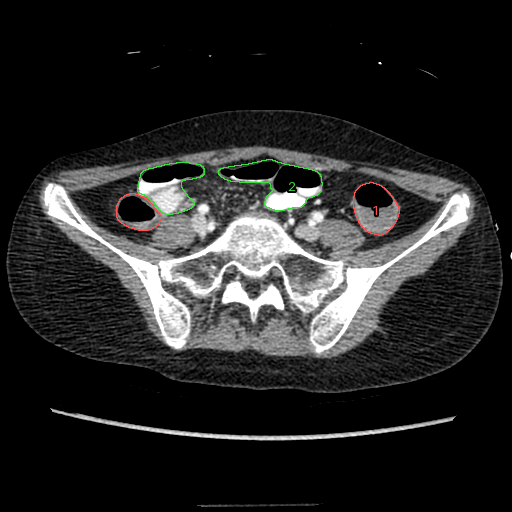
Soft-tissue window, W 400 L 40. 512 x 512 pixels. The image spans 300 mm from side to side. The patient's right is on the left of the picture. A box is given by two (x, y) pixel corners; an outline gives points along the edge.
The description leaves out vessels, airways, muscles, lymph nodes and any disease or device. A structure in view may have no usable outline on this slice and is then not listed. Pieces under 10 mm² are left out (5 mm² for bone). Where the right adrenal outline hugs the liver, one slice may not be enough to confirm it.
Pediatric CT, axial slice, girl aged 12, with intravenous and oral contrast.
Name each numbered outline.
1: large intestine
2: small intestine
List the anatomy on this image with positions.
The small intestine is at (137, 162)-(204, 214); outline (266, 159) (317, 171) (321, 176) (321, 191) (317, 195) (309, 197) (301, 207) (274, 210) (264, 205) (266, 196) (272, 190) (268, 182) (230, 181) (218, 174) (218, 170) (223, 167). Large intestine at (116, 193)-(161, 230); (353, 182)-(399, 235). Bones at outline (49, 184) (64, 190) (81, 219) (104, 241) (152, 265) (189, 256) (212, 246) (226, 235) (233, 222) (250, 217) (275, 222) (292, 241) (317, 258) (341, 261) (343, 278) (329, 293) (321, 298) (318, 296) (318, 304) (314, 306) (290, 296) (284, 275) (276, 265) (255, 276) (244, 273) (233, 264) (223, 272) (219, 283) (203, 294) (195, 294) (181, 279) (166, 279) (158, 266) (161, 287) (189, 313) (185, 342) (175, 347) (162, 334) (150, 297) (133, 268) (99, 240) (48, 213) (44, 192); outline (236, 282) (240, 284) (241, 288) (246, 293) (247, 297) (252, 301) (257, 299) (270, 286) (273, 286) (278, 291) (283, 304) (283, 308) (279, 309) (272, 303) (263, 303) (257, 308) (256, 313) (252, 313) (250, 311) (249, 306) (240, 301) (223, 302) (222, 298) (227, 286) (231, 283); outline (456, 194) (460, 197) (465, 194) (468, 197) (469, 205) (465, 208) (467, 219) (440, 231) (387, 267) (374, 280) (339, 338) (330, 347) (316, 351) (316, 346) (310, 339) (312, 319) (346, 290) (347, 269) (378, 267) (397, 257) (426, 234). Skin surface: outline (226, 110) (301, 110) (333, 116) (454, 164) (469, 174) (485, 195) (503, 258) (503, 280) (497, 309) (489, 328) (475, 347) (452, 367) (421, 381) (349, 393) (313, 393) (298, 389) (240, 389) (186, 383) (143, 367) (81, 357) (53, 345) (34, 331) (18, 312) (10, 293) (6, 250) (16, 211) (38, 173) (53, 160) (67, 154) (119, 142) (187, 118).